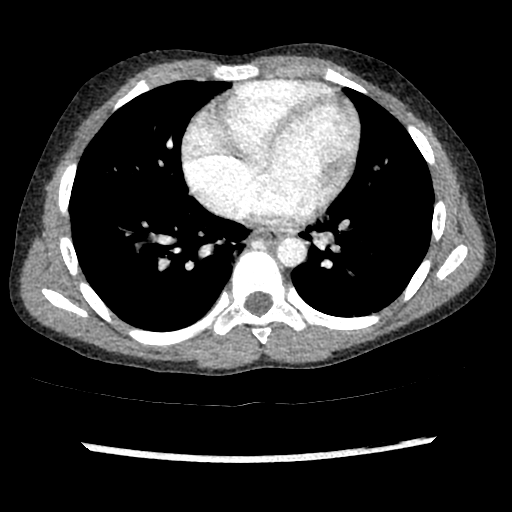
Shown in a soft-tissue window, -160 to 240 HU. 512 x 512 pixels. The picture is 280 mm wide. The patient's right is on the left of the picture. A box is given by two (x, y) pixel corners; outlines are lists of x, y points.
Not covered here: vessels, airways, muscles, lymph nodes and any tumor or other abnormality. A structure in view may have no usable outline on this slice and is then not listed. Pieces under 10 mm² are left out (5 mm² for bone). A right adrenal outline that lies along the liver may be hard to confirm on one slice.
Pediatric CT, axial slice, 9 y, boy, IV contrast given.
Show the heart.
Outline (278, 78) (315, 79) (336, 86) (355, 108) (360, 128) (349, 179) (316, 218) (295, 227) (243, 223) (213, 213) (190, 191) (182, 165) (184, 133) (205, 104) (242, 82).
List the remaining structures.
- Right lung: outline (185, 80) (226, 84) (198, 106) (181, 136) (179, 161) (187, 194) (209, 213) (240, 224) (247, 233) (238, 241) (221, 236) (202, 243) (193, 254) (194, 258) (183, 263) (183, 268) (191, 272) (205, 258) (212, 256) (217, 247) (228, 244) (234, 247) (229, 260) (229, 276) (200, 317) (176, 329) (145, 329) (125, 321) (113, 311) (87, 279) (72, 237) (70, 197) (82, 155) (108, 119) (142, 94) with a hole (170, 131) (174, 138) (172, 150) (165, 147) with a hole (142, 219) (157, 233) (176, 235) (184, 249) (182, 253) (172, 254) (167, 251) (168, 246) (146, 244) (130, 260) (133, 247) (128, 244) (139, 240) (146, 231) (139, 223) with a hole (117, 225) (132, 229) (135, 233) (125, 238) (123, 232) (116, 227) with a hole (164, 253) (168, 254) (172, 264) (167, 270) (158, 272) (155, 259)
- Spinal canal: outline (254, 291) (264, 292) (270, 297) (271, 306) (265, 313) (255, 314) (250, 312) (246, 308) (245, 299) (249, 293)
- Esophagus: outline (261, 225) (273, 226) (280, 229) (283, 232) (284, 237) (277, 246) (270, 247) (258, 241) (252, 236) (252, 232) (254, 229) (257, 226)
- Left lung: outline (347, 89) (371, 99) (404, 128) (425, 161) (433, 189) (431, 230) (425, 254) (401, 292) (380, 309) (364, 315) (325, 313) (307, 303) (292, 280) (292, 273) (309, 260) (313, 247) (330, 255) (342, 252) (336, 234) (331, 229) (321, 230) (318, 227) (324, 225) (332, 212) (348, 200) (346, 190) (358, 162) (362, 124) with a hole (384, 157) (388, 163) (374, 172) (371, 165) (381, 165) with a hole (340, 217) (348, 217) (357, 227) (338, 234) (335, 228) with a hole (322, 255) (334, 262) (330, 270) (318, 265)
- Skeleton: outline (44, 288) (61, 294) (71, 303) (84, 310) (87, 315) (84, 317) (72, 311) (55, 306) (43, 294) (42, 290); outline (73, 164) (75, 165) (75, 173) (71, 184) (67, 206) (65, 211) (63, 212) (58, 204) (60, 180) (66, 169); outline (62, 238) (67, 238) (71, 242) (75, 252) (77, 260) (77, 269) (75, 274) (72, 274) (70, 272) (63, 260) (60, 249) (60, 240); outline (82, 283) (86, 284) (91, 288) (101, 300) (108, 311) (110, 318) (109, 321) (104, 319) (97, 313) (86, 301) (80, 289) (80, 284); outline (142, 80) (144, 81) (148, 89) (116, 107) (115, 105) (117, 102); outline (252, 251) (264, 252) (275, 262) (284, 288) (283, 298) (301, 317) (305, 325) (303, 328) (297, 330) (282, 321) (264, 324) (242, 322) (224, 334) (219, 334) (215, 332) (214, 324) (224, 311) (222, 310) (214, 316) (209, 325) (179, 342) (152, 345) (144, 344) (131, 336) (129, 333) (132, 330) (161, 333) (192, 326) (213, 310) (224, 292) (228, 295) (230, 306) (234, 301) (234, 270) (240, 258) with a hole (257, 290) (269, 293) (273, 300) (273, 305) (261, 317) (251, 314) (243, 307) (245, 297); outline (248, 65) (256, 68) (257, 73) (244, 79) (224, 79) (221, 77) (217, 77) (214, 74) (214, 72) (219, 67) (222, 66) (234, 67); (252, 327)-(271, 343); outline (290, 288) (293, 288) (298, 296) (306, 304) (323, 314) (340, 318) (375, 316) (377, 317) (377, 321) (367, 327) (351, 330) (331, 329) (326, 326) (310, 323) (303, 316) (301, 311) (288, 300) (287, 294); outline (328, 69) (333, 70) (349, 80) (355, 82) (360, 85) (365, 91) (359, 91) (346, 85) (342, 85) (326, 79) (325, 76); outline (427, 260) (429, 261) (429, 269) (424, 280) (414, 294) (410, 298) (405, 299) (405, 292) (412, 277) (421, 264); outline (410, 126) (419, 130) (425, 136) (434, 155) (434, 160) (432, 163) (426, 160) (412, 138) (408, 129); outline (439, 202) (442, 202) (445, 207) (446, 217) (444, 229) (439, 238) (436, 239) (432, 228) (432, 219) (435, 206); outline (460, 245) (465, 246) (467, 249) (465, 257) (452, 271) (444, 278) (440, 279) (437, 276) (438, 271) (449, 255)
- Outer skin contour: outline (298, 43) (332, 44) (389, 65) (429, 100) (464, 143) (479, 170) (495, 243) (493, 267) (481, 289) (462, 307) (423, 329) (337, 363) (299, 369) (268, 367) (225, 375) (154, 371) (92, 359) (28, 326) (16, 312) (9, 289) (18, 217) (46, 143) (81, 86) (117, 62) (154, 50) (243, 54)